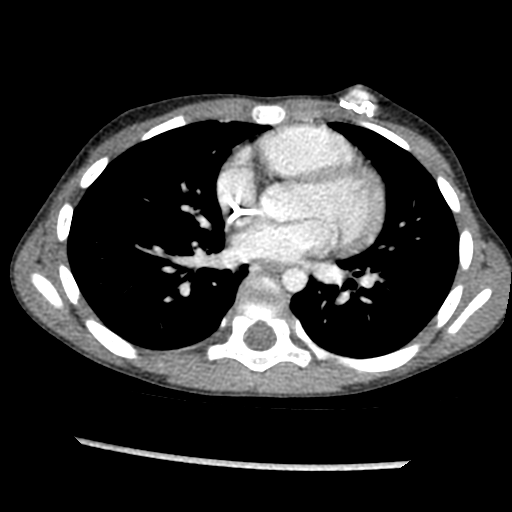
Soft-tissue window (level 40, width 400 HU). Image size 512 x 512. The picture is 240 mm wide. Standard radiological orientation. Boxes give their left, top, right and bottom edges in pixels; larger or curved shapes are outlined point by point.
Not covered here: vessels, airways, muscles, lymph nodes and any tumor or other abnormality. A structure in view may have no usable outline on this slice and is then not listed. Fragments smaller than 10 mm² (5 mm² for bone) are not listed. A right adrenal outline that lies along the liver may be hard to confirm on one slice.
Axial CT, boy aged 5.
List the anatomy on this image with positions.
[{"structure": "spinal canal", "location": ["left=244, top=322, right=276, bottom=349"]},
{"structure": "right lung", "location": ["outline (208, 118) (244, 119) (268, 127) (228, 160) (217, 180) (217, 198) (226, 235) (221, 259) (229, 266) (246, 264) (248, 273) (232, 307) (209, 337) (175, 350) (144, 349) (106, 327) (80, 293) (66, 257) (66, 240) (74, 206) (81, 193) (122, 150) (162, 132)"]},
{"structure": "left lung", "location": ["outline (335, 122) (371, 130) (412, 155) (433, 178) (453, 216) (458, 234) (457, 267) (439, 308) (405, 344) (372, 357) (342, 355) (320, 346) (308, 335) (290, 307) (292, 297) (311, 279) (336, 286) (335, 302) (339, 305) (348, 301) (360, 288) (371, 288) (380, 279) (368, 267) (349, 269) (339, 265) (341, 260) (363, 252) (379, 235) (386, 216) (386, 186) (370, 160) (332, 127)"]},
{"structure": "heart", "location": ["outline (302, 124) (320, 125) (336, 132) (373, 169) (382, 191) (375, 233) (362, 249) (338, 258) (286, 261) (248, 257) (239, 252) (228, 238) (217, 198) (220, 174) (229, 158) (246, 144) (277, 128)"]},
{"structure": "esophagus", "location": ["left=264, top=262, right=282, bottom=275"]},
{"structure": "skeleton", "location": ["outline (34, 274) (42, 276) (52, 285) (61, 300) (61, 305) (56, 306) (51, 303) (36, 287) (32, 280)", "left=57, top=204, right=72, bottom=240", "left=59, top=266, right=78, bottom=303", "left=80, top=158, right=107, bottom=187", "outline (88, 320) (92, 320) (98, 323) (126, 342) (134, 350) (135, 356) (131, 358) (124, 357) (109, 350) (89, 330) (86, 324)", "left=143, top=116, right=184, bottom=139", "outline (248, 303) (269, 306) (274, 309) (274, 317) (284, 320) (287, 324) (290, 341) (297, 348) (309, 353) (310, 359) (306, 365) (302, 366) (291, 361) (280, 361) (263, 371) (257, 371) (250, 369) (235, 358) (210, 359) (209, 349) (228, 341) (232, 334) (234, 318) (244, 314) (243, 306) with a hole (257, 319) (266, 321) (275, 332) (277, 340) (268, 350) (251, 350) (242, 340) (246, 329)", "left=222, top=319, right=225, bottom=326", "left=253, top=106, right=284, bottom=123", "outline (296, 321) (299, 322) (301, 328) (310, 341) (317, 348) (327, 354) (325, 357) (319, 358) (309, 345) (298, 336) (295, 330)", "outline (413, 345) (417, 346) (416, 352) (406, 362) (400, 366) (389, 370) (377, 372) (361, 371) (345, 364) (340, 360) (340, 358) (354, 360) (376, 358)", "outline (363, 122) (375, 124) (394, 133) (407, 143) (409, 147) (408, 149) (400, 146) (380, 133) (367, 127) (362, 123)", "outline (459, 285) (462, 287) (462, 291) (458, 304) (446, 322) (438, 326) (437, 317) (440, 308) (451, 291)", "left=438, top=177, right=459, bottom=211", "outline (487, 288) (491, 291) (491, 293) (486, 301) (469, 315) (454, 333) (449, 332) (448, 329) (450, 326) (459, 317) (471, 301) (480, 292)", "left=460, top=231, right=473, bottom=269"]},
{"structure": "outer skin contour", "location": ["outline (351, 86) (375, 90) (424, 120) (443, 137) (455, 154) (482, 214) (510, 247) (510, 303) (496, 329) (483, 341) (429, 369) (362, 393) (311, 399) (216, 397) (159, 387) (100, 365) (51, 335) (23, 309) (10, 279) (16, 247) (80, 150) (117, 116) (145, 104) (179, 96) (210, 93) (254, 96) (322, 94)"]}]